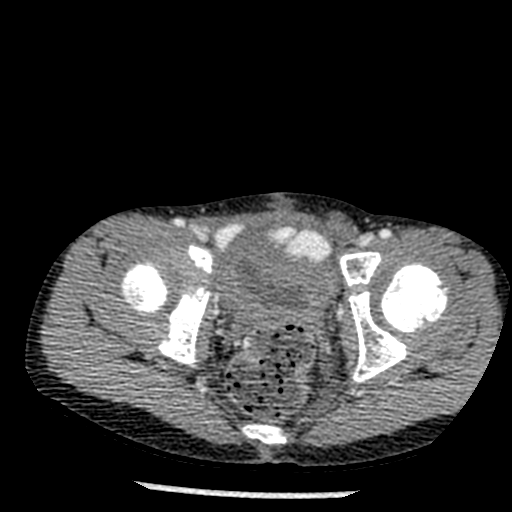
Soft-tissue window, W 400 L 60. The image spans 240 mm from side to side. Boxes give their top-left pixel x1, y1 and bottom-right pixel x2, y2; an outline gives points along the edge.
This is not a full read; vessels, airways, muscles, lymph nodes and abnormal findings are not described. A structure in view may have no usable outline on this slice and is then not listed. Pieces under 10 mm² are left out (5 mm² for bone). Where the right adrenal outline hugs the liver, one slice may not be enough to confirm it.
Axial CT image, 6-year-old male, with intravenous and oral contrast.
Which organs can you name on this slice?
Right femoral head, small intestine, rectum, urinary bladder and left femoral head.
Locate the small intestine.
Outline [234, 219, 245, 221, 249, 225, 238, 230, 228, 240, 222, 250, 216, 250, 211, 243, 211, 235, 213, 230, 217, 226]; outline [275, 224, 293, 224, 319, 230, 330, 239, 334, 246, 334, 251, 325, 262, 314, 266, 291, 257, 279, 251, 272, 238, 263, 229].
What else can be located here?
- Right femoral head: outline [136, 263, 151, 264, 165, 283, 167, 292, 165, 300, 155, 311, 140, 311, 134, 308, 123, 295, 121, 287, 122, 279, 128, 269]
- Rectum: outline [270, 319, 308, 325, 317, 339, 307, 401, 295, 416, 283, 424, 244, 415, 230, 404, 217, 382, 218, 371, 240, 350, 252, 327, 257, 322]
- Urinary bladder: outline [249, 228, 261, 232, 279, 254, 335, 274, 337, 290, 318, 317, 299, 321, 263, 315, 238, 302, 220, 286, 218, 276, 224, 254, 229, 244]
- Left femoral head: outline [411, 265, 423, 266, 434, 271, 444, 281, 446, 293, 442, 307, 435, 317, 415, 331, 407, 332, 398, 329, 388, 321, 382, 311, 381, 304, 382, 298, 397, 271, 404, 266]
- Other bones: outline [201, 287, 205, 293, 209, 292, 210, 294, 197, 328, 194, 343, 195, 361, 189, 364, 165, 355, 158, 346, 163, 340, 168, 341, 170, 339, 168, 337, 170, 332, 169, 316, 177, 307, 182, 295, 192, 295]; x1=188 y1=245 x2=212 y2=273; outline [248, 425, 267, 425, 276, 427, 279, 429, 280, 434, 284, 436, 286, 440, 283, 443, 266, 443, 259, 438, 249, 437, 243, 431, 243, 428]; outline [358, 252, 377, 252, 380, 256, 380, 261, 375, 267, 367, 283, 365, 284, 360, 282, 352, 284, 350, 286, 348, 285, 342, 272, 340, 258, 346, 254]; outline [365, 291, 369, 293, 369, 314, 372, 321, 380, 329, 386, 331, 405, 345, 406, 354, 403, 359, 383, 371, 363, 381, 356, 381, 353, 376, 358, 365, 359, 342, 349, 297]
- Skin surface: outline [269, 192, 318, 194, 371, 212, 443, 226, 482, 246, 510, 277, 510, 301, 485, 368, 465, 402, 437, 435, 412, 451, 351, 465, 304, 467, 219, 463, 166, 453, 126, 439, 77, 415, 41, 391, 26, 363, 28, 324, 50, 267, 70, 242, 100, 220, 124, 210, 197, 204]